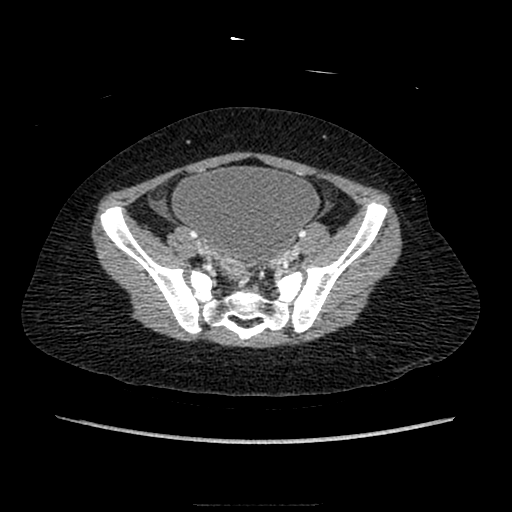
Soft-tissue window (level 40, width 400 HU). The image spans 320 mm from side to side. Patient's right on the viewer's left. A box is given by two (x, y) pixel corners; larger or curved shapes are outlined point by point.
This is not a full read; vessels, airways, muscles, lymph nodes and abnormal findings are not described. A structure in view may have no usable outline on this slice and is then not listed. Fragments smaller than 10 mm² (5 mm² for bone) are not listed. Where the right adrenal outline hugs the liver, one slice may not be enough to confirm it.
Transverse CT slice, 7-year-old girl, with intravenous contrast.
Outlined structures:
Large intestine: outline (221, 256) (230, 258) (242, 264) (247, 270) (247, 278) (244, 280) (234, 280) (227, 277) (221, 271) (219, 266) (219, 259)
Urinary bladder: outline (236, 166) (262, 167) (291, 174) (309, 182) (317, 193) (315, 213) (288, 247) (268, 259) (245, 261) (229, 255) (174, 214) (172, 196) (181, 180)
Bones: outline (116, 206) (121, 209) (123, 220) (132, 237) (147, 256) (162, 267) (183, 270) (183, 280) (192, 295) (196, 292) (191, 282) (193, 271) (205, 274) (211, 280) (209, 291) (211, 298) (204, 301) (195, 298) (199, 307) (197, 311) (199, 331) (192, 333) (179, 324) (148, 271) (135, 258) (116, 245) (107, 234) (100, 216) (109, 208); outline (294, 272) (301, 274) (300, 287) (297, 294) (288, 303) (289, 316) (279, 329) (267, 327) (259, 333) (242, 339) (224, 325) (207, 326) (202, 312) (208, 302) (224, 299) (237, 292) (248, 292) (279, 301) (281, 294) (277, 283) with a hole (229, 314) (242, 318) (258, 315) (264, 318) (264, 322) (252, 328) (241, 328) (227, 318); outline (372, 202) (386, 209) (375, 237) (354, 262) (345, 267) (336, 278) (311, 325) (303, 331) (296, 331) (292, 314) (294, 302) (308, 278) (306, 270) (309, 267) (328, 266) (343, 254) (356, 236) (364, 220) (367, 207)
Skin surface: outline (232, 106) (275, 108) (321, 118) (361, 137) (412, 178) (424, 197) (432, 224) (461, 262) (479, 298) (475, 326) (456, 350) (436, 363) (382, 385) (328, 395) (233, 397) (129, 385) (59, 361) (30, 341) (22, 324) (22, 303) (44, 241) (71, 194) (100, 166) (148, 134) (190, 115)